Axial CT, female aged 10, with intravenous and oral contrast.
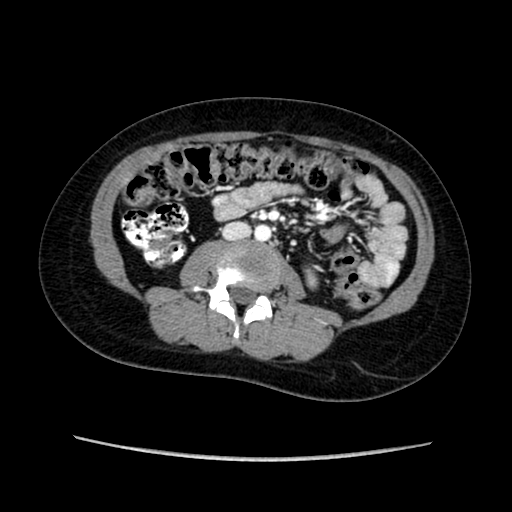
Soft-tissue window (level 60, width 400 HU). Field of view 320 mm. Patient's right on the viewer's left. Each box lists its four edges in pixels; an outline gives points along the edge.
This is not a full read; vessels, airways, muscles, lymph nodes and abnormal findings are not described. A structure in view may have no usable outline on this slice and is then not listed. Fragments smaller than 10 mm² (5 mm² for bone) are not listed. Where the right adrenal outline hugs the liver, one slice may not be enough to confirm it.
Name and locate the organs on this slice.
| Structure | Location |
|---|---|
| Large intestine | outline (286, 140) (297, 143) (295, 151) (301, 157) (309, 157) (315, 149) (329, 149) (363, 160) (373, 168) (373, 172) (359, 175) (342, 170) (324, 190) (306, 186) (300, 175) (290, 180) (251, 177) (209, 187) (193, 185) (176, 197) (189, 214) (186, 227) (175, 234) (186, 245) (187, 251) (161, 268) (150, 268) (142, 252) (122, 233) (122, 216) (128, 209) (121, 200) (122, 190) (156, 156) (193, 143) (233, 141) (275, 148); left=319, top=221, right=348, bottom=243; left=326, top=188, right=342, bottom=202; outline (344, 247) (356, 252) (361, 257) (356, 270) (360, 281) (364, 285) (381, 292) (383, 295) (377, 304) (364, 311) (356, 311) (352, 309) (345, 301) (338, 299) (334, 295) (337, 276) (331, 268) (331, 258) (338, 250); about 57.6 cm² on this slice |
| Small intestine | outline (270, 180) (300, 184) (304, 188) (305, 194) (275, 195) (268, 201) (251, 207) (240, 217) (221, 222) (214, 218) (213, 207) (210, 203) (210, 200) (214, 196) (238, 187) (249, 186) (255, 182); outline (346, 175) (376, 178) (381, 183) (387, 200) (400, 202) (405, 208) (406, 218) (403, 224) (408, 231) (405, 242) (406, 251) (399, 261) (399, 272) (388, 287) (370, 285) (360, 278) (358, 270) (360, 264) (374, 259) (366, 243) (366, 233) (368, 227) (379, 223) (378, 210) (353, 182) (350, 184) (353, 195) (344, 199) (340, 183); about 22.9 cm² on this slice |
| Left kidney | left=305, top=268, right=316, bottom=287 |
| Skeleton | left=194, top=286, right=200, bottom=290; outline (227, 267) (236, 268) (244, 277) (242, 280) (228, 284) (225, 287) (229, 296) (229, 304) (234, 310) (234, 321) (210, 307) (210, 294) (207, 291) (212, 289) (218, 281) (218, 268) (225, 269); left=234, top=325, right=238, bottom=338; left=244, top=296, right=271, bottom=323 |
| Outer skin contour | outline (241, 96) (307, 100) (366, 116) (406, 140) (442, 182) (465, 233) (471, 291) (465, 321) (456, 342) (445, 357) (419, 380) (377, 399) (331, 403) (235, 379) (143, 369) (118, 363) (94, 352) (80, 342) (52, 311) (39, 276) (40, 239) (54, 202) (75, 172) (109, 139) (138, 120) (191, 102) |